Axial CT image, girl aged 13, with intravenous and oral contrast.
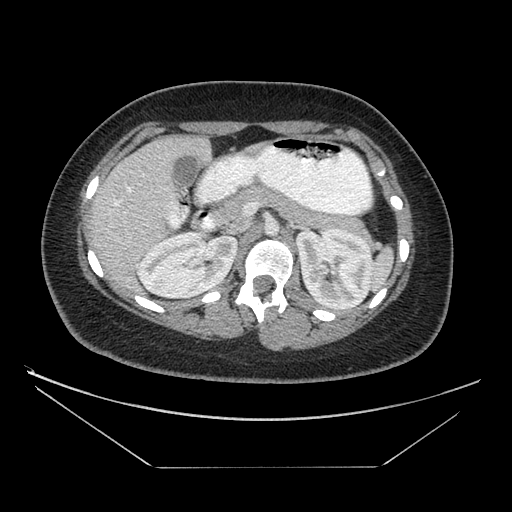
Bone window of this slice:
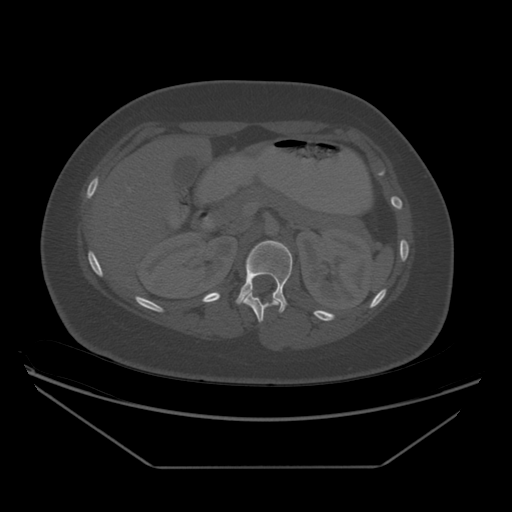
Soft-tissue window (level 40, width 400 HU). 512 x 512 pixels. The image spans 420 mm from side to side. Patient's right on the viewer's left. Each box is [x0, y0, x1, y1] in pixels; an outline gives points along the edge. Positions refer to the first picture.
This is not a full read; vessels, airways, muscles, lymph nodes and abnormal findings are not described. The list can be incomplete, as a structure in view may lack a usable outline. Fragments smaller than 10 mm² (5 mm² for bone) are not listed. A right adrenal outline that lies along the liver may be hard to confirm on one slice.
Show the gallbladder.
At [172, 155, 198, 186].
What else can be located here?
- Liver: outline 170,136 205,137 210,142 212,157 203,164 194,154 187,153 171,162 176,205 166,220 169,232 137,261 136,276 145,295 134,295 121,287 101,263 90,234 90,209 100,185 120,161 150,142; [244, 142, 265, 151]
- Right kidney: outline 192,231 207,238 229,235 237,241 235,255 226,275 217,284 190,297 170,298 148,290 138,275 138,265 142,258 158,243 177,234
- Large intestine: outline 181,188 186,188 189,192 190,212 182,224 176,229 173,229 168,223 168,218 177,210 177,192
- Duodenum: [190, 209, 222, 232]
- Stomach: outline 278,138 330,141 357,152 371,179 373,204 370,209 356,216 309,211 261,184 244,187 211,205 198,206 194,202 198,178 211,161 236,152 254,154
- Pancreas: outline 253,186 265,188 288,204 305,212 331,217 358,218 365,224 371,237 371,242 346,229 338,227 316,228 296,223 286,219 269,205 257,200 246,202 241,209 244,216 224,226 227,203 240,192
- Spinal canal: [253, 276, 271, 293]
- Left kidney: outline 327,229 342,230 360,237 371,256 368,290 357,305 346,309 338,310 320,303 312,296 302,276 297,235 303,231 313,231 319,236
- Spleen: [372, 246, 393, 291]
- Skeleton: outline 95,177 97,177 98,184 96,190 89,198 86,196 86,192 88,185; outline 89,251 93,252 100,264 100,267 103,272 103,274 100,276 92,269 90,265 88,259; outline 136,296 144,297 152,301 160,306 163,309 163,311 155,311 140,305 135,299; [202, 291, 220, 302]; outline 265,240 275,240 288,247 292,255 292,269 282,288 286,302 283,311 278,311 279,305 269,305 264,309 264,317 260,322 248,305 244,303 239,304 236,302 236,299 241,287 245,283 246,259 250,251 258,243 with a hole 262,274 271,275 277,285 271,295 272,300 270,303 266,302 263,304 258,297 252,294 252,280; [313, 309, 334, 321]; outline 384,288 386,290 385,295 375,306 370,307 370,302 374,296 381,289; [390, 196, 402, 209]; [399, 239, 408, 261]
- Outer skin contour: outline 213,80 300,82 334,88 376,108 407,140 437,186 453,238 453,274 447,313 437,335 424,351 391,369 355,379 308,385 236,385 178,379 133,369 91,351 68,331 48,290 40,249 46,209 62,170 85,138 126,104 163,88